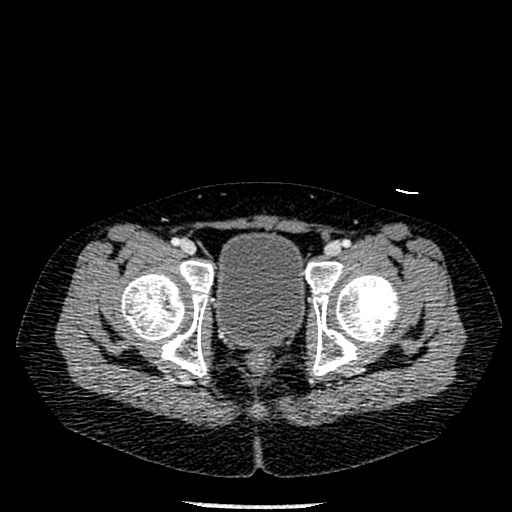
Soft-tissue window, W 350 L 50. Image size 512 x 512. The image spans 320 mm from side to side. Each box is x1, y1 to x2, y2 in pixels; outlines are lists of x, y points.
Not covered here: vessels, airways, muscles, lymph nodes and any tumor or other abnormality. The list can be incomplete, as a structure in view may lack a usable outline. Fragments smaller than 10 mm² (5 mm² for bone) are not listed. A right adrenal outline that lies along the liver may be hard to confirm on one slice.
Axial CT, 11 y, male, with intravenous contrast.
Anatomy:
| Label | Position |
|---|---|
| Urinary bladder | outline [252, 233, 274, 234, 289, 240, 302, 259, 304, 305, 301, 321, 291, 337, 275, 345, 236, 344, 224, 335, 218, 323, 216, 298, 222, 249, 230, 239] |
| Rectum | outline [253, 350, 264, 350, 268, 353, 270, 358, 269, 366, 266, 372, 259, 376, 253, 375, 247, 364, 248, 354] |
| Right proximal femur | outline [146, 275, 158, 275, 169, 280, 177, 289, 182, 307, 182, 316, 178, 326, 167, 336, 158, 339, 142, 337, 126, 319, 122, 309, 122, 297, 128, 285, 137, 278] |
| Left proximal femur | outline [368, 276, 382, 278, 392, 286, 396, 296, 397, 310, 392, 324, 382, 335, 376, 339, 365, 341, 350, 335, 341, 324, 337, 315, 337, 301, 340, 292, 348, 283, 357, 278] |
| Other bones | outline [188, 261, 210, 264, 213, 272, 200, 324, 200, 345, 205, 364, 205, 372, 201, 376, 162, 357, 162, 347, 164, 344, 184, 334, 191, 327, 194, 320, 192, 296, 194, 294, 200, 296, 203, 293, 202, 291, 192, 289, 191, 284, 180, 272, 182, 263]; x1=178 y1=287 x2=185 y2=299; outline [311, 262, 337, 262, 342, 266, 341, 273, 328, 291, 314, 293, 312, 290, 310, 284, 306, 279, 305, 274, 306, 268]; outline [324, 294, 328, 299, 325, 316, 326, 327, 341, 334, 355, 346, 356, 359, 352, 359, 349, 362, 339, 365, 321, 375, 317, 375, 313, 367, 316, 360, 318, 327, 316, 311, 313, 307, 312, 301, 316, 296, 322, 296] |
| Skin surface | outline [228, 182, 289, 182, 332, 190, 436, 224, 456, 236, 469, 250, 493, 294, 499, 312, 499, 332, 477, 383, 459, 410, 433, 438, 379, 461, 326, 475, 276, 477, 257, 473, 246, 477, 209, 477, 162, 467, 102, 445, 71, 430, 56, 415, 34, 383, 18, 349, 18, 330, 24, 310, 51, 255, 76, 231, 119, 212, 192, 188] |